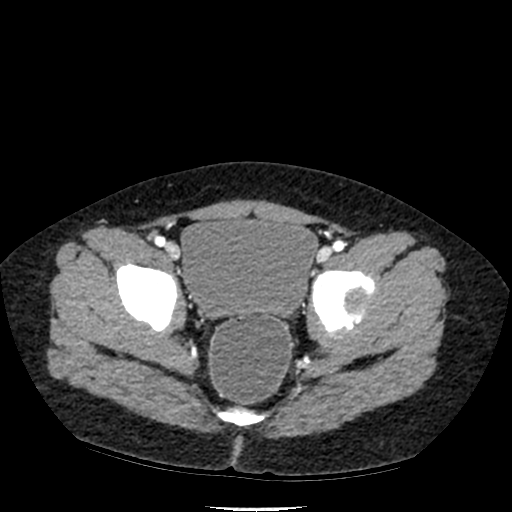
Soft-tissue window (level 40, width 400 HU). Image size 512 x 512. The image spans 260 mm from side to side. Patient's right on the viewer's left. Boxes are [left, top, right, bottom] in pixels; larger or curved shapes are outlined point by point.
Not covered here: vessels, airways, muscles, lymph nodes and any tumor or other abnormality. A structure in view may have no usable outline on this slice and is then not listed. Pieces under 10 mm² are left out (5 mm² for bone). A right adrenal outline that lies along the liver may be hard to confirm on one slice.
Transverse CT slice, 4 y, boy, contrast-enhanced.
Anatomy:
[{"structure": "bladder", "location": ["outline 236,219 300,226 315,235 317,246 307,273 305,294 292,312 213,316 206,313 190,294 183,271 183,230 192,224"]},
{"structure": "rectum", "location": ["outline 249,315 269,315 281,320 291,337 291,355 285,374 272,394 251,403 238,403 222,396 213,386 209,372 209,347 215,330 221,324"]},
{"structure": "bone", "location": ["outline 128,264 164,272 170,275 175,283 177,296 171,318 169,323 160,331 156,331 147,322 137,320 126,310 122,303 116,273 121,266", "[218, 410, 263, 425]", "[313, 270, 374, 332]"]},
{"structure": "body surface (skin)", "location": ["outline 231,161 299,165 373,186 409,204 465,240 492,264 505,281 509,300 478,380 446,425 412,456 372,469 307,476 165,465 84,441 64,424 38,389 22,358 1,300 1,260 44,228 123,188 164,174"]}]